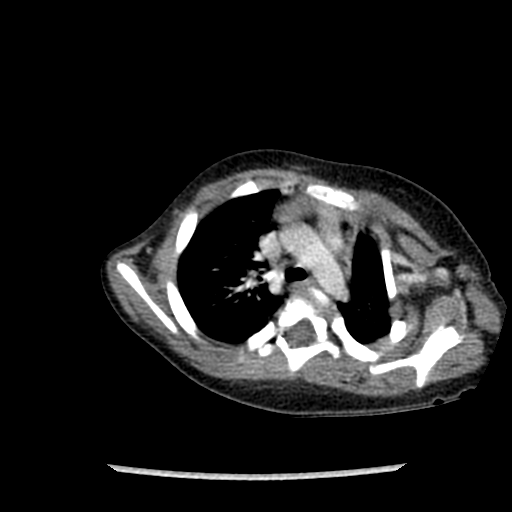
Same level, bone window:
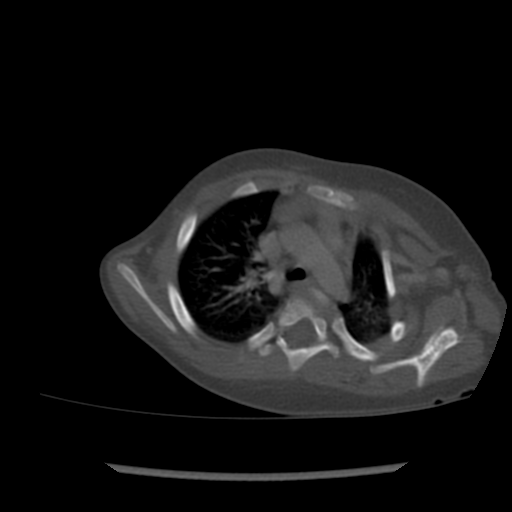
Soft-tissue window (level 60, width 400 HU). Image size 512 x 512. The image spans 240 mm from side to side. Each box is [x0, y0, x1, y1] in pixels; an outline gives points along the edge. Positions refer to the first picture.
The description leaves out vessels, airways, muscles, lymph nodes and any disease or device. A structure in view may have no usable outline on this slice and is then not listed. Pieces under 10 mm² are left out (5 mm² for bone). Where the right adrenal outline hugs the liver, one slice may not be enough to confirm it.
Axial CT image, male, 2 years old, IV contrast given.
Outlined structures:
Right lung: outline 272,190 277,192 277,196 265,228 253,243 244,273 236,284 223,285 221,287 226,293 209,305 217,306 228,299 229,306 242,301 247,306 259,304 262,289 276,298 277,304 265,316 263,324 253,328 245,339 218,339 200,328 182,296 178,282 180,260 199,225 220,207 236,198. The thymus is at [277, 196, 320, 221]. Esophagus at [288, 277, 314, 291]. The spinal canal is at [289, 322, 314, 347]. The left lung is at outline 361,238 369,239 379,256 387,303 383,308 377,308 370,301 365,300 363,306 356,307 355,310 363,312 362,318 366,323 376,327 381,323 387,323 389,328 384,333 373,329 362,340 358,340 348,330 346,320 339,306 348,304 356,298 356,293 352,290 352,263 356,245. Bones at outline 118,264 124,264 134,272 149,298 173,323 176,329 174,332 166,326 148,303 126,280 119,271 117,267; outline 168,284 171,284 177,290 192,319 192,334 187,332 180,325 172,311 168,298; outline 190,213 194,214 197,218 195,227 187,243 178,252 176,251 176,238 178,231 182,222; [232, 181, 258, 196]; outline 270,322 273,323 275,332 265,342 270,346 271,350 267,355 263,356 260,355 258,351 259,349 257,347 250,349 250,338 254,334 263,329; outline 294,299 300,299 308,304 314,310 313,313 316,316 325,320 325,332 327,336 323,341 337,347 337,357 334,357 333,354 326,349 322,350 306,360 297,369 293,371 290,369 286,355 276,342 278,335 285,340 290,349 301,347 307,348 322,342 318,339 314,326 311,320 307,317 303,317 295,323 285,326 280,332 281,327 278,323 280,315 285,310 288,302 291,303; outline 316,185 324,186 331,188 334,191 340,191 348,194 353,198 350,202 356,207 351,209 348,207 341,207 332,203 328,203 312,195 307,190 308,187; outline 336,317 342,318 345,329 354,340 378,355 375,359 362,361 350,355 346,351 344,342 332,328 332,323 334,318; outline 441,325 444,328 452,327 457,334 461,336 460,341 447,349 441,355 428,371 425,380 420,386 416,383 417,370 413,365 398,366 375,374 370,371 371,366 374,367 380,364 402,360 418,354 428,338; [382, 250, 396, 297]; [390, 320, 406, 342]. Skin surface at outline 255,149 288,150 387,170 423,187 454,213 483,254 504,306 491,354 480,376 466,392 449,401 396,413 346,417 285,416 238,403 201,386 123,322 102,284 102,266 107,256 148,226 203,170 223,158.